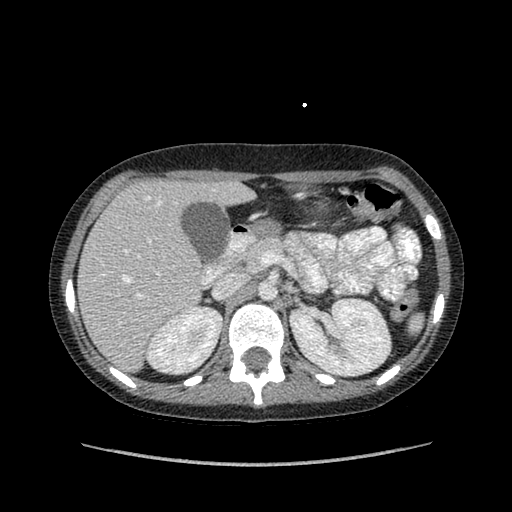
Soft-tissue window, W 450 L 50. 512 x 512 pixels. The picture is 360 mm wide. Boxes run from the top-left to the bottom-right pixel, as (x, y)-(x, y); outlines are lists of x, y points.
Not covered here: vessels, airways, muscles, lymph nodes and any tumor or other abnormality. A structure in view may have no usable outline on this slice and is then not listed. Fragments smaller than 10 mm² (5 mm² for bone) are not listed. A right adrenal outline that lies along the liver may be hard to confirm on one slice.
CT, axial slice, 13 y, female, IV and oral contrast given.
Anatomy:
Spinal canal: (244, 347)-(268, 368)
Liver: outline (141, 180) (236, 180) (256, 196) (227, 206) (212, 199) (198, 198) (181, 207) (177, 226) (200, 266) (200, 299) (161, 322) (147, 340) (141, 369) (127, 372) (111, 363) (92, 340) (79, 308) (77, 275) (84, 246) (102, 212) (125, 188)
Gallbladder: (180, 201)-(229, 263)
Spleen: (407, 313)-(424, 336)
Stomach: (252, 218)-(281, 236)
Pancreas: outline (263, 237) (277, 237) (281, 239) (283, 244) (282, 251) (275, 251) (271, 249) (263, 250) (259, 254) (259, 258) (266, 266) (266, 268) (263, 272) (256, 276) (252, 276) (245, 272) (237, 271) (235, 265) (240, 256) (259, 238)
Duodenum: outline (241, 224) (251, 228) (255, 234) (255, 239) (236, 257) (234, 262) (227, 269) (213, 280) (210, 287) (202, 287) (201, 276) (203, 269) (207, 266) (216, 263) (224, 256) (229, 244) (233, 228)
Small intestine: outline (374, 225) (383, 227) (388, 235) (395, 226) (402, 225) (414, 231) (419, 240) (418, 276) (397, 300) (387, 300) (376, 287) (365, 295) (337, 294) (329, 286) (323, 293) (309, 293) (302, 289) (298, 268) (284, 244) (288, 232) (322, 232) (340, 237) (352, 230)
Large intestine: (346, 182)-(404, 223); outline (412, 287) (415, 287) (415, 290) (418, 295) (418, 302) (416, 306) (404, 318) (397, 321) (392, 321) (389, 318) (390, 310) (394, 304) (397, 303) (402, 296)
Right adrenal gland: (205, 298)-(211, 302)
Right kidney: outline (197, 306) (212, 307) (222, 317) (221, 331) (207, 358) (198, 367) (183, 374) (165, 374) (154, 370) (146, 360) (146, 349) (153, 334) (170, 317)
Left kidney: outline (347, 298) (372, 303) (385, 321) (391, 342) (383, 362) (365, 373) (349, 376) (335, 375) (312, 362) (299, 348) (290, 324) (292, 310) (303, 308) (314, 317) (325, 333) (331, 334) (336, 330) (332, 305)
Bones: (65, 280)-(74, 311); outline (111, 367) (126, 375) (135, 384) (135, 387) (133, 388) (126, 385) (114, 376) (109, 369); (184, 375)-(201, 386); outline (249, 304) (259, 304) (271, 309) (277, 315) (283, 329) (283, 342) (279, 356) (284, 378) (280, 382) (268, 381) (261, 387) (262, 402) (260, 404) (254, 403) (255, 394) (247, 382) (233, 382) (229, 378) (234, 359) (233, 350) (229, 344) (230, 322) (240, 308) with a hole (253, 345) (265, 348) (272, 358) (267, 365) (267, 372) (263, 371) (258, 377) (252, 373) (246, 374) (246, 367) (240, 360) (243, 353); (315, 373)-(334, 384); outline (395, 365) (398, 365) (400, 368) (398, 372) (387, 381) (382, 384) (378, 384) (376, 382) (377, 380) (386, 371) (391, 369); outline (428, 214) (436, 221) (438, 225) (440, 233) (440, 236) (438, 238) (435, 238) (430, 233) (426, 225) (425, 218); (433, 294)-(444, 322)
Skin surface: outline (210, 142) (364, 146) (400, 158) (429, 185) (445, 208) (459, 241) (463, 259) (463, 293) (447, 345) (415, 384) (387, 403) (368, 411) (317, 419) (243, 423) (182, 419) (139, 411) (110, 397) (81, 371) (56, 329) (48, 295) (52, 250) (66, 215) (82, 192) (119, 162) (161, 148)